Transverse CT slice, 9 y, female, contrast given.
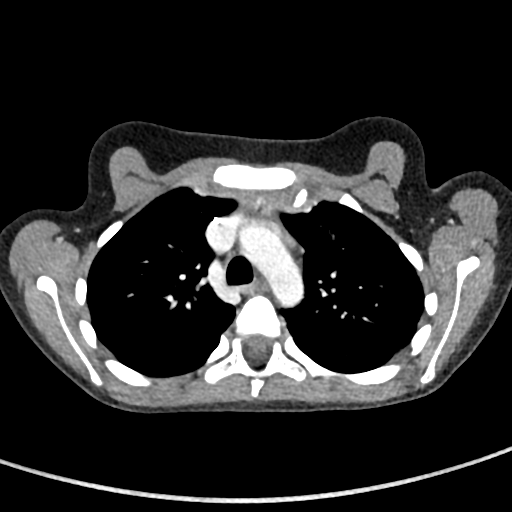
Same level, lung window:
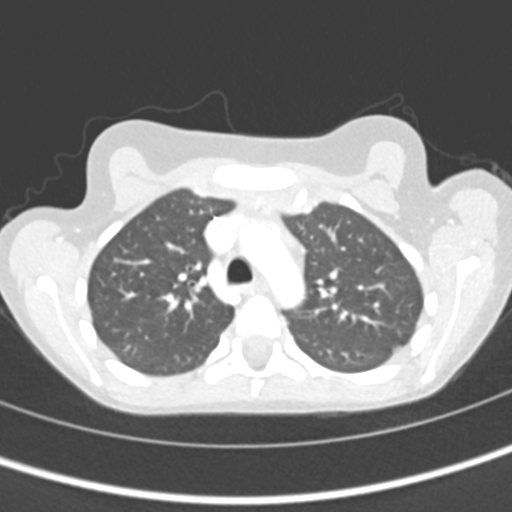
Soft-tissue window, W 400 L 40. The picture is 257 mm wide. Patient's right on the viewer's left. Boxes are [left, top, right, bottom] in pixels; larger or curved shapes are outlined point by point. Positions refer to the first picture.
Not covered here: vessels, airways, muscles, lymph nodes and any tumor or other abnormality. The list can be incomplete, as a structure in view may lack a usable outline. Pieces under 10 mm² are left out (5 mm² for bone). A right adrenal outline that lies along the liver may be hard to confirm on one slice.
On this slice:
Spinal canal: outline 254,335 264,336 269,339 272,343 272,353 269,359 264,365 259,367 248,363 245,360 242,353 244,343 248,338
Right lung: outline 181,188 200,198 230,200 234,204 231,210 214,215 205,225 203,237 211,258 205,274 193,284 189,292 191,297 183,303 192,318 192,305 198,300 195,293 208,286 220,302 233,308 233,318 200,365 182,373 150,375 123,363 98,336 88,303 88,279 101,250 135,216 155,200 with a hole 167,241 184,252 170,250 165,244 with a hole 167,293 173,293 180,300 170,312 167,303 161,299; about 45.7 cm² on this slice
Left lung: outline 323,202 344,206 376,226 409,263 423,295 423,306 409,340 395,347 382,363 364,371 337,371 315,361 298,346 284,314 286,310 301,306 306,299 306,249 287,227 284,218 309,214 with a hole 328,227 336,233 334,242 325,231 with a hole 319,277 324,281 324,287 334,285 338,289 331,298 319,296 319,285 315,282 with a hole 352,313 366,315 380,323 374,326 358,318 354,322; about 39.8 cm² on this slice
Esophagus: [250, 277, 269, 293]
Skeleton: outline 40,276 47,276 52,279 55,283 57,289 57,302 65,325 74,341 100,379 100,384 97,384 92,380 87,366 68,339 58,317 56,305 53,298 47,292 38,289 37,280; [75, 278, 86, 305]; [79, 320, 95, 347]; [97, 221, 121, 246]; outline 108,360 114,360 133,370 146,379 149,383 147,385 132,385 121,380 106,365 106,362; outline 236,338 240,340 241,354 244,360 254,372 259,373 266,368 273,352 273,346 275,343 278,343 280,345 281,352 289,360 298,365 297,369 300,372 302,370 305,372 305,377 298,381 278,371 269,375 232,373 220,378 214,383 206,381 206,371 232,353 232,342; [208, 335, 228, 362]; outline 234,164 253,168 285,168 294,173 295,179 292,183 285,187 274,189 228,187 214,181 213,175 220,166; outline 256,296 262,296 266,298 272,305 275,315 280,323 278,335 267,336 261,333 242,334 237,331 236,320 239,313 244,305 251,298; [251, 379, 263, 396]; outline 288,337 290,337 298,349 312,361 322,368 335,374 327,376 312,375 303,364 286,351 284,344; [293, 189, 306, 207]; [340, 194, 361, 211]; outline 389,365 398,366 399,369 392,377 384,382 376,384 358,384 346,377 347,375 368,372; [399, 243, 422, 270]; [412, 324, 431, 354]; outline 472,256 475,256 479,260 479,265 472,270 464,278 462,282 459,292 457,312 447,337 437,355 434,365 434,375 431,379 423,383 421,381 421,378 426,372 434,352 438,347 452,316 456,300 457,265 462,260; [425, 293, 437, 315]
Outer skin contour: outline 368,117 391,118 410,128 421,144 427,172 433,179 440,181 466,172 482,172 511,189 510,299 471,355 441,386 427,395 359,410 126,411 102,403 70,380 33,343 1,300 1,226 33,210 66,209 76,205 86,191 92,149 100,136 116,125 140,121 215,134 302,139 321,136